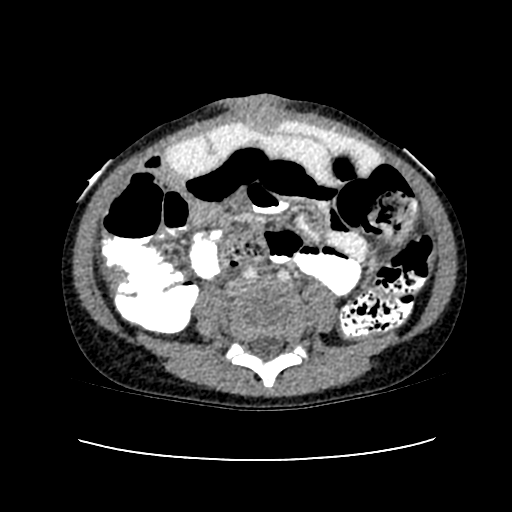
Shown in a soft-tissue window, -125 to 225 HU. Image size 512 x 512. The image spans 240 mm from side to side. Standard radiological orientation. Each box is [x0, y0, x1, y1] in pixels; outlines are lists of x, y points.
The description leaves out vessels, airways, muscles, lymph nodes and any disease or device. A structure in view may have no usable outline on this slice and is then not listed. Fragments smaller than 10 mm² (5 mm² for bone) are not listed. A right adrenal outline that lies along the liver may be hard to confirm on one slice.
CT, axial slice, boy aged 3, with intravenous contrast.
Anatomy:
Large intestine at outline 139,169 151,171 163,186 158,233 161,249 200,288 189,322 174,333 154,332 127,322 112,303 102,276 102,213 123,178; [219, 229, 268, 273]; outline 382,162 390,162 399,169 417,195 421,218 437,246 437,260 433,273 417,296 413,315 406,323 382,335 351,341 340,336 337,315 359,288 377,245 371,236 345,223 336,211 334,199 345,182 364,178. The small intestine is at outline 256,117 287,117 335,130 367,141 387,157 374,163 365,175 345,179 331,199 339,219 371,242 357,284 342,298 334,295 319,280 300,271 292,260 282,265 273,263 266,237 255,227 239,227 221,237 217,260 223,273 208,280 194,277 160,243 166,190 154,171 137,164 148,154 183,138. Skeleton: outline 234,344 237,344 245,353 258,358 263,364 270,362 283,354 293,353 298,346 304,351 305,356 300,357 301,361 298,364 290,365 282,369 275,376 273,384 268,387 264,384 263,379 251,368 244,365 235,364 230,358 227,357 229,350. Outer skin contour: outline 252,94 274,94 324,104 360,120 417,159 437,181 455,213 466,253 466,283 457,319 437,353 416,373 385,391 315,407 274,411 226,409 171,401 141,395 114,383 90,363 76,341 64,304 61,262 72,216 88,182 103,165 158,126 211,102.